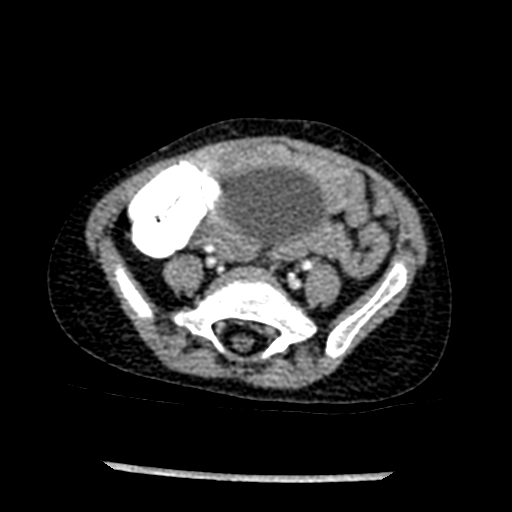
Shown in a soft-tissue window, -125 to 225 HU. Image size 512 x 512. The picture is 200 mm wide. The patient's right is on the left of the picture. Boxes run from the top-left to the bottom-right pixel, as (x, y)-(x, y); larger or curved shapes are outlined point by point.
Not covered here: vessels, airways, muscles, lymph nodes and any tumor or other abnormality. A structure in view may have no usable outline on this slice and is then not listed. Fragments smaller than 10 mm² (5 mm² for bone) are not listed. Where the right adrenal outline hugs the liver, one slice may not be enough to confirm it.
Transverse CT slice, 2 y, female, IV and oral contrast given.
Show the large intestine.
Outline (354, 171) (363, 175) (369, 217) (383, 228) (389, 241) (387, 253) (380, 264) (370, 274) (353, 278) (334, 259) (318, 254) (309, 254) (285, 263) (272, 263) (268, 254) (278, 242) (309, 231) (326, 221) (344, 219) (346, 185); (372, 186)-(395, 220); about 9.1 cm² on this slice.
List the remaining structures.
- Small intestine: outline (266, 140) (281, 142) (290, 150) (347, 166) (349, 172) (344, 182) (342, 208) (334, 213) (329, 211) (322, 182) (308, 171) (287, 164) (255, 165) (227, 177) (212, 199) (215, 213) (256, 248) (252, 259) (239, 262) (223, 259) (215, 247) (201, 237) (160, 258) (147, 255) (136, 246) (128, 204) (160, 172) (192, 156); about 17.8 cm² on this slice
- Urinary bladder: outline (260, 168) (288, 168) (317, 181) (325, 197) (325, 211) (320, 220) (269, 246) (260, 246) (235, 230) (216, 211) (214, 197) (231, 177); about 9.9 cm² on this slice
- Skeleton: (117, 269)-(150, 316); outline (235, 282) (260, 282) (269, 285) (309, 319) (316, 329) (309, 336) (289, 343) (283, 350) (264, 357) (263, 353) (282, 334) (281, 330) (273, 325) (239, 317) (218, 319) (210, 327) (221, 345) (222, 348) (219, 349) (209, 338) (193, 333) (186, 325) (176, 322) (175, 317) (178, 314) (196, 310) (209, 296); outline (396, 264) (402, 265) (406, 272) (405, 284) (358, 328) (357, 332) (342, 353) (334, 357) (330, 355) (326, 351) (326, 348) (328, 338) (332, 331) (341, 322) (361, 309) (376, 294)
- Outer skin contour: outline (250, 116) (313, 120) (348, 132) (387, 160) (429, 207) (441, 231) (449, 266) (451, 325) (439, 362) (431, 374) (410, 391) (391, 399) (357, 405) (292, 405) (236, 399) (154, 381) (117, 369) (79, 347) (58, 323) (48, 295) (48, 262) (58, 231) (78, 201) (113, 172) (193, 130) (230, 118)